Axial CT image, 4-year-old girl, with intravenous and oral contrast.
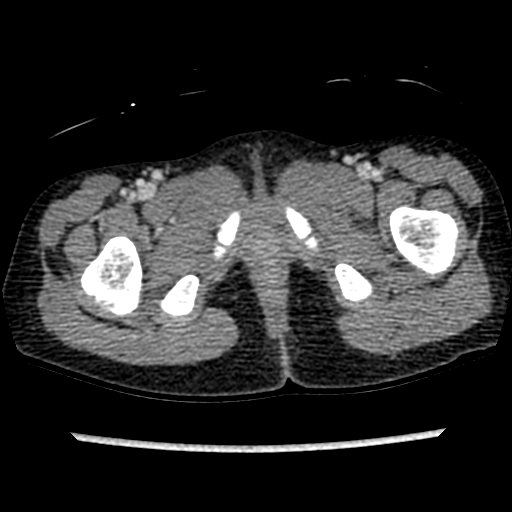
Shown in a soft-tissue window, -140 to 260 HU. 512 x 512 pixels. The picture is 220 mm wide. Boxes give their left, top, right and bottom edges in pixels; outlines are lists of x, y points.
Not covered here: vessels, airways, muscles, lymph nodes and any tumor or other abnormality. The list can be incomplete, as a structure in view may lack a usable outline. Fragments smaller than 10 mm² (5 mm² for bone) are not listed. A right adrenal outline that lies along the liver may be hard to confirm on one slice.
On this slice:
Right proximal femur: outline (115, 236) (124, 236) (133, 243) (141, 265) (141, 282) (137, 303) (131, 310) (123, 313) (112, 311) (89, 295) (81, 282) (85, 270) (100, 255) (108, 241); 6.1 cm²
Rectum: left=242, top=227, right=282, bottom=269; 2.6 cm²
Left proximal femur: outline (401, 207) (441, 212) (453, 221) (457, 233) (457, 246) (447, 265) (437, 270) (429, 270) (400, 251) (396, 245) (390, 216); 6.0 cm²
Other bones: left=161, top=275, right=198, bottom=316; left=212, top=247, right=223, bottom=258; left=218, top=212, right=239, bottom=245; left=286, top=208, right=310, bottom=238; left=304, top=236, right=317, bottom=248; left=335, top=263, right=371, bottom=301
Skin surface: outline (255, 130) (282, 130) (329, 143) (430, 135) (453, 141) (472, 152) (491, 173) (510, 209) (510, 303) (493, 341) (480, 351) (441, 367) (378, 385) (331, 390) (285, 387) (258, 394) (209, 398) (162, 395) (120, 387) (39, 361) (21, 349) (1, 302) (1, 277) (28, 209) (48, 186) (65, 176) (91, 168) (184, 156) (227, 136)